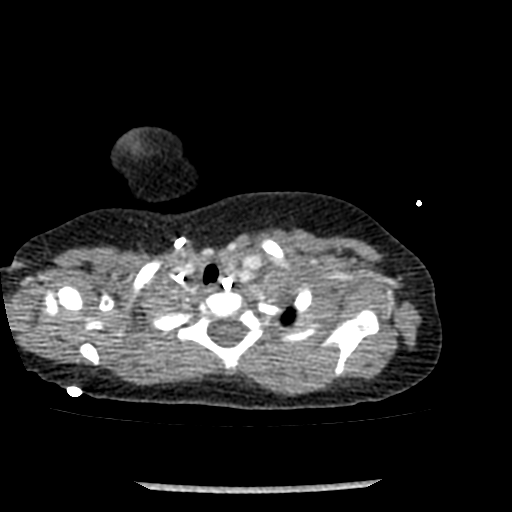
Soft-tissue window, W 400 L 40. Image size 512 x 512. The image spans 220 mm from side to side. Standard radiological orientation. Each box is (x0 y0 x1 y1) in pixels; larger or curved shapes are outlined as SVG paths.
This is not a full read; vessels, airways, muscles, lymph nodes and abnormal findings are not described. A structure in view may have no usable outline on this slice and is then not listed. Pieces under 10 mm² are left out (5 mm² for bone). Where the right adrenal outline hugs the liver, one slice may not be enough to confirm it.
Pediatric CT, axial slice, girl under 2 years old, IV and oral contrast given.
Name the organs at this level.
Spinal canal and esophagus.
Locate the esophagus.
At (217 271 240 291).
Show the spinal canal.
At (206 317 246 348).
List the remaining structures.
- Skeleton: (46 293 57 314); (57 286 81 310); (80 343 98 363); (86 321 101 329); (99 295 113 311); (134 262 159 290); (154 314 189 328); outline M246 311H250L260 323L259 328L261 330V335L238 357L236 360L237 363L234 366L227 367L224 360L212 350L191 339H183L178 333L182 328L192 326L204 317L209 321L206 327L207 336L216 345L222 348H232L241 342L251 331L250 328L240 319V317Z; (206 293 241 316); (262 240 282 259); (286 329 313 340); (295 289 311 311); outline M364 310H368L374 314L378 324V329L375 333L368 334L361 339L345 359L343 363V369L339 373H336L335 370L339 359L340 348L335 342H331L325 345L324 344L335 330L348 320L354 319Z
- Outer skin contour: outline M146 126L169 132L182 145L193 166L194 192L199 198L263 191L316 192L347 201L378 222L420 260L431 278L441 324V346L431 370L411 387L378 401L303 410H243L113 401L75 395L35 373L23 359L1 305L4 300L1 267L35 236L81 214L122 202L128 195V189L116 167L114 150L126 133Z